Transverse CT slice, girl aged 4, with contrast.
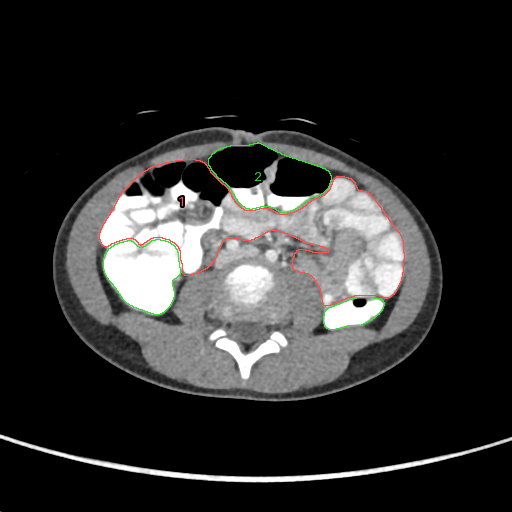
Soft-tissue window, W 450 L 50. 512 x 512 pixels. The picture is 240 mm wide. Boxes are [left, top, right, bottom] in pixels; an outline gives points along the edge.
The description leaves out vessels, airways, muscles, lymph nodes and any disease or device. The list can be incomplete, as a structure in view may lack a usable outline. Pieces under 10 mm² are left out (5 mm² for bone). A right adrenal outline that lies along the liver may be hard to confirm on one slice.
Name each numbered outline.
1: small intestine
2: large intestine
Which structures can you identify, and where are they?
- Small intestine: outline 183,159 204,162 245,210 266,207 280,214 293,212 323,195 336,176 351,178 359,190 368,192 375,199 402,237 403,272 396,291 387,298 355,295 323,305 314,279 307,273 294,270 291,264 298,249 313,252 329,250 277,230 251,240 225,239 213,262 190,275 182,273 180,251 168,239 154,237 140,245 127,238 103,246 99,232 121,192 148,168
- Large intestine: outline 155,239 168,241 175,246 181,272 172,281 173,300 160,314 153,314 126,303 103,270 104,254 114,244 131,240 142,247; outline 257,142 287,156 325,168 331,175 328,188 287,212 269,206 245,208 211,170 208,158 226,146; outline 356,297 381,298 384,302 383,308 374,318 361,325 348,325 336,329 328,329 324,326 323,315 324,311 328,307
- Bones: outline 217,330 224,331 225,334 221,335 220,337 227,338 235,342 239,350 244,355 247,355 256,350 261,344 268,340 274,332 280,333 284,337 286,344 284,346 281,345 277,352 264,354 257,359 251,365 249,375 246,378 243,378 241,376 239,366 235,358 228,351 217,347 216,342 219,338 210,338 210,336; outline 246,264 266,268 273,275 274,286 270,291 264,293 255,303 245,303 233,298 231,286 226,282 227,277 231,272 237,267
- Skin surface: outline 209,126 225,126 251,133 274,130 306,133 368,164 411,200 437,245 441,262 441,295 429,330 408,356 379,375 334,393 300,400 262,401 209,397 161,387 110,363 77,335 61,309 53,279 54,246 70,208 91,184 121,162 170,137